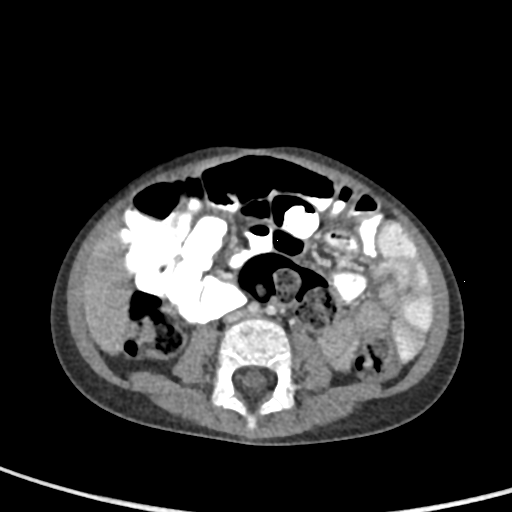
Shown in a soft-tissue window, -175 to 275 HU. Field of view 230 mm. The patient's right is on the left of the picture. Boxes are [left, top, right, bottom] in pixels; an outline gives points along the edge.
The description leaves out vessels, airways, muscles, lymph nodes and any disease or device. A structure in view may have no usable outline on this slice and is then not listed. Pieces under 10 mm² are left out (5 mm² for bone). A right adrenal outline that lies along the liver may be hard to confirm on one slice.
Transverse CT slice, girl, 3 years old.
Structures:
Liver: outline 113,218 117,221 126,300 118,348 114,353 106,353 92,339 85,322 83,280 96,238
Small intestine: outline 249,153 288,158 375,196 385,214 408,233 429,277 434,313 421,349 407,364 402,365 397,348 388,336 371,332 353,350 349,370 337,372 314,338 332,328 340,318 341,308 335,288 318,268 280,251 259,251 244,260 234,274 234,281 247,298 247,303 194,329 165,297 128,287 119,221 130,196 151,182 194,172
Large intestine: outline 134,289 165,299 184,321 190,335 183,350 177,356 161,361 142,361 128,359 120,354 119,347 128,296; outline 266,251 279,252 311,266 328,279 339,305 339,317 331,327 317,332 303,330 282,305 260,303 238,286 235,276 241,265 251,256; [351, 334, 400, 382]
Bones: outline 249,320 270,322 283,332 289,349 289,379 292,386 292,402 288,407 264,413 262,407 274,393 278,382 277,373 260,364 238,366 231,374 233,395 245,410 254,416 255,422 252,425 248,425 238,411 218,405 214,401 221,366 221,349 226,334 232,327
Skin surface: outline 278,143 301,145 361,173 403,203 441,248 455,277 463,310 461,353 443,392 422,413 397,427 352,439 299,445 249,445 166,431 124,419 91,401 64,371 56,354 50,323 52,293 58,271 84,224 111,196 174,156 212,147 213,144 262,146